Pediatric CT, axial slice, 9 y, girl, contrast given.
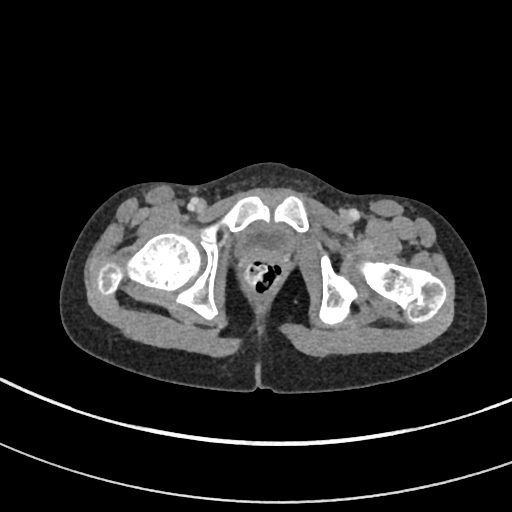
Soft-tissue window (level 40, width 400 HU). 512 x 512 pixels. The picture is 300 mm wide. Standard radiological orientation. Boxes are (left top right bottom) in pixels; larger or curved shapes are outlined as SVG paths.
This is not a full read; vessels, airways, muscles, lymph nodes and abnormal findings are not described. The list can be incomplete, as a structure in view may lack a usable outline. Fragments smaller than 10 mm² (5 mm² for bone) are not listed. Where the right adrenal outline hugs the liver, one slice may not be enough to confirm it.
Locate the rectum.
Outline M256 259H277L283 264L284 268L280 281L275 288L265 297H257L254 295L249 289L244 278V270L246 265L250 261Z.
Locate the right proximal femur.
Outline M165 233L184 236L197 248L200 264L193 278L177 289L164 290L124 277L110 295L100 292L97 283L98 275L104 264L129 260L153 236Z.
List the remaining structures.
- Urinary bladder: outline M255 221H262L269 224H286L294 234V245L290 249L285 250H241L239 248L240 245L238 238L243 230Z
- Left proximal femur: outline M365 260L422 269L433 274L444 284L446 289V296L440 309L427 321L422 323L410 321L399 304L379 294L368 285L358 269Z
- Other bones: outline M210 228L215 229V244L217 248V264L213 279V300L216 313L211 318H206L191 307L181 303L178 300V297L195 283L206 268L208 257L202 244V239L206 231Z; outline M253 196L257 197L267 208L270 214L269 218L256 219L251 221L240 230H232L225 223V217L237 203L245 198Z; outline M290 197L296 198L303 207L307 219V227L303 231L296 229L285 221H278L274 218V214L277 208L287 198Z; outline M323 258H327L333 271L337 275L344 278L355 291V296L350 303L347 314L336 323H327L320 316L324 291L322 283Z
- Skin surface: outline M264 162L298 168L354 194L411 198L439 213L466 245L483 285L487 314L485 326L473 345L425 373L363 389L329 393H233L175 385L126 371L90 355L69 337L59 307L64 270L83 227L107 199L134 184H198Z